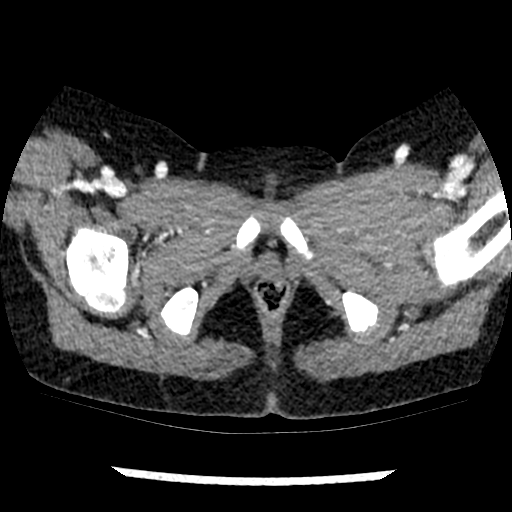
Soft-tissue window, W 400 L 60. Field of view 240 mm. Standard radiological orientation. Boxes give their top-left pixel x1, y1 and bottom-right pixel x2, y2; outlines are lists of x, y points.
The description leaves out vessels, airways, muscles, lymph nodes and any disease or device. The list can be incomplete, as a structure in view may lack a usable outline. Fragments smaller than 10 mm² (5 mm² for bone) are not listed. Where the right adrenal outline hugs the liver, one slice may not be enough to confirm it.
Pediatric CT, axial slice, female aged 7, with intravenous contrast.
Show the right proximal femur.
Outline [81, 228, 119, 236, 127, 243, 123, 304, 116, 311, 105, 312, 96, 309, 72, 284, 66, 250]; 9.0 cm².
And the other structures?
- Rectum: x1=254 y1=278 x2=289 y2=318; 2.5 cm²
- Urinary bladder: x1=256 y1=251 x2=281 y2=275; 1.1 cm²
- Other bones: x1=161 y1=287 x2=198 y2=335; x1=236 y1=217 x2=260 y2=249; outline [287, 217, 295, 223, 301, 232, 306, 241, 307, 250, 312, 255, 310, 258, 307, 258, 302, 253, 299, 252, 282, 234, 280, 226]; x1=342 y1=291 x2=378 y2=332; outline [498, 191, 501, 191, 504, 196, 506, 210, 494, 214, 485, 221, 468, 238, 467, 247, 472, 253, 476, 253, 508, 221, 509, 241, 473, 275, 445, 285, 439, 278, 435, 266, 434, 241, 465, 223]
- Skin surface: outline [72, 89, 89, 92, 154, 120, 204, 149, 249, 144, 306, 145, 333, 154, 345, 152, 379, 125, 434, 95, 453, 97, 481, 136, 510, 205, 510, 302, 479, 376, 461, 389, 408, 405, 316, 420, 198, 417, 142, 411, 71, 395, 42, 383, 27, 367, 1, 301, 1, 208, 33, 131, 54, 100]